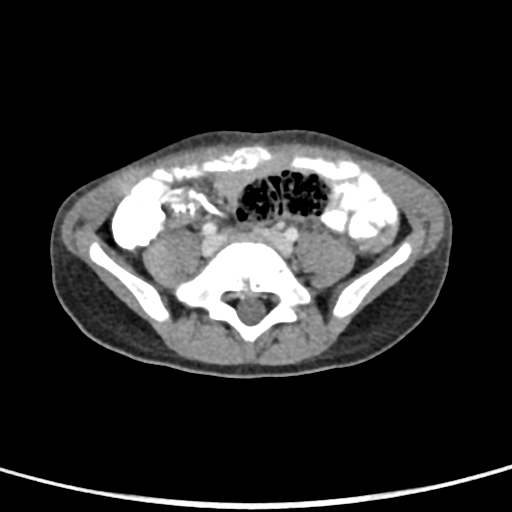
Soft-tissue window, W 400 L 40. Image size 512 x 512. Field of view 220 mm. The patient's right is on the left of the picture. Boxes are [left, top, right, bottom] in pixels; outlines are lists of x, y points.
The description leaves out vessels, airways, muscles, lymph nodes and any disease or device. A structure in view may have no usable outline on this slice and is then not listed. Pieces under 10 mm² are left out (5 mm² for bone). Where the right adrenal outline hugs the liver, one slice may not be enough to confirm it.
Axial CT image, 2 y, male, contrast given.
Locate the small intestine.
Outline 244,146 353,160 372,173 387,190 398,209 397,221 373,235 353,241 338,237 318,222 330,207 334,188 323,174 307,168 282,169 253,177 234,193 233,211 227,217 205,208 198,222 178,228 168,226 159,201 138,200 130,193 137,183 159,167 203,160 with a hole 198,175 216,178 216,191 222,200 224,213 195,189 173,186 182,178.
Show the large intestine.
Outline 126,196 130,196 137,201 144,199 156,201 165,214 164,229 144,247 126,249 120,246 112,235 112,218 119,203; outline 283,169 316,172 329,182 331,196 325,212 317,217 287,216 268,224 254,225 250,229 241,228 234,216 234,207 241,188 252,180; outline 393,223 397,224 398,226 397,233 392,243 385,249 378,253 363,253 357,249 357,240 372,238 381,230.
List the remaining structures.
Bones: outline 94,243 96,243 114,263 150,285 156,291 162,305 168,314 165,319 160,321 148,314 135,295 116,275 96,263 91,258 90,247; outline 242,242 270,247 309,295 307,302 290,307 296,316 293,321 273,323 252,341 246,340 228,321 210,317 207,308 190,305 176,293 182,284 197,277 223,249 with a hole 226,290 244,294 274,292 281,302 257,325 246,326 235,311 220,300 220,295; outline 405,243 410,247 410,252 406,259 386,272 368,290 351,312 344,316 336,315 334,313 334,308 342,292 357,279 387,261
Skin surface: outline 218,129 307,129 330,134 399,162 438,192 451,219 449,262 433,305 406,336 382,353 354,365 292,376 228,378 191,373 127,357 97,343 75,324 57,297 51,271 51,234 62,204 88,182 156,148 192,134